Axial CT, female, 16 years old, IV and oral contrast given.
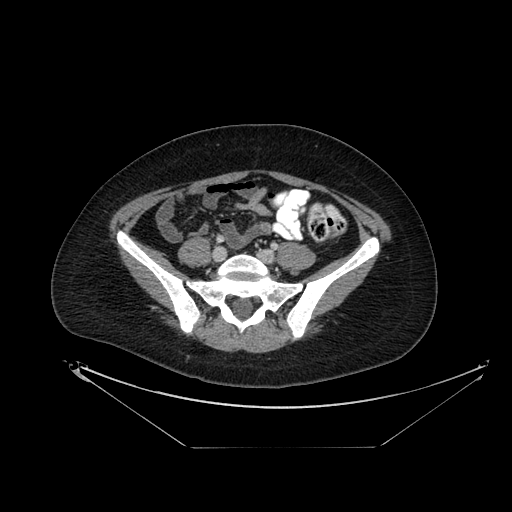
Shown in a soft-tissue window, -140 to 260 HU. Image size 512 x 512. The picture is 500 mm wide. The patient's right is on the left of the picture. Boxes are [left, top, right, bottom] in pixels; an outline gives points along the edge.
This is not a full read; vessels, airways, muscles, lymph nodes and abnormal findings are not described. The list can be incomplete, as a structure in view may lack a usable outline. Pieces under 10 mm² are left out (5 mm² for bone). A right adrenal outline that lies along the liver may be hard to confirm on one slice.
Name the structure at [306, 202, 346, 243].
Large intestine.
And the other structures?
Small intestine: outline 180,192 182,193 182,196 180,198 177,196 174,199 174,213 168,221 174,224 179,230 182,236 182,240 171,243 164,237 159,230 154,216 160,205 166,199 171,196 176,196; outline 204,223 208,225 208,229 205,235 189,237 186,235 188,232 196,232 199,230; outline 248,180 253,181 258,188 268,186 258,202 273,212 278,209 272,205 272,196 277,191 300,188 311,192 307,211 300,219 302,241 288,241 277,233 269,233 257,235 240,248 232,248 218,227 219,219 232,218 239,234 257,220 271,223 276,219 258,215 252,209 226,210 229,204 248,201 232,191 222,194 216,200 215,209 203,207 203,195 189,191 191,188 203,185
Bones: outline 120,231 160,267 181,280 184,289 192,299 199,313 197,319 192,325 191,331 186,332 182,329 180,319 174,309 172,300 167,290 155,274 118,242 117,235; outline 242,254 259,260 267,269 265,275 271,280 282,284 300,283 302,288 288,297 275,311 267,309 262,320 240,330 235,324 224,319 217,305 209,304 187,282 219,280 221,278 218,273 219,268 230,258 with a hole 235,270 255,272 263,277 252,282 236,281 225,276 228,272 with a hole 228,294 241,297 255,295 263,303 249,319 242,321 225,304 224,300; outline 371,238 375,238 378,242 379,248 377,252 359,265 336,278 325,289 312,310 303,333 299,337 295,337 287,321 288,315 298,302 307,284 322,278 342,266 367,240
Skin surface: outline 232,124 291,124 337,138 380,166 409,198 433,251 437,300 426,332 402,357 366,371 308,385 278,389 229,387 180,375 112,345 80,337 58,320 50,295 54,262 66,234 93,194 109,178 157,146 191,132